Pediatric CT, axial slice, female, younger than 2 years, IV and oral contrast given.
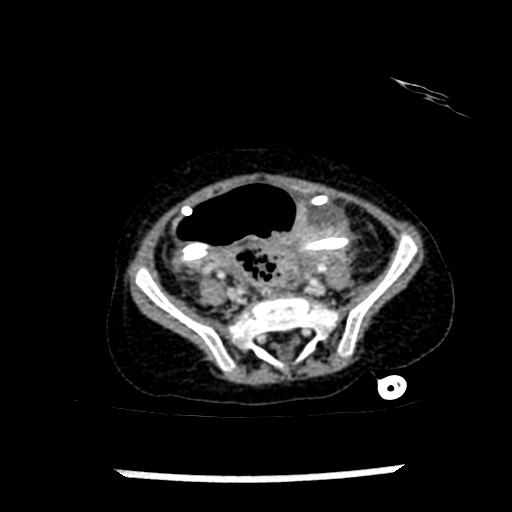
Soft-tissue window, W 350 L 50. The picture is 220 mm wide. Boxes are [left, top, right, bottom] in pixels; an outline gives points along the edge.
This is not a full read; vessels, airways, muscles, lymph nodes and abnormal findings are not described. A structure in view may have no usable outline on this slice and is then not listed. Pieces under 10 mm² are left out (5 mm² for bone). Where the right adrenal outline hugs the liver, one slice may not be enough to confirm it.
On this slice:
| Organ or tissue | Where |
|---|---|
| Small intestine | outline 308,197 321,198 343,209 353,233 354,250 351,263 338,260 327,265 320,261 316,264 311,277 307,281 303,281 302,265 296,251 295,241 303,214 300,201; about 6.4 cm² on this slice |
| Large intestine | outline 251,181 278,184 299,204 301,216 294,237 294,250 301,269 299,286 287,290 256,287 218,269 197,274 178,273 171,262 170,227 173,220 195,202; about 20.6 cm² on this slice |
| Skeleton | outline 142,268 147,271 160,292 176,309 191,320 207,326 214,331 219,338 225,352 234,364 230,370 224,370 220,366 210,347 195,330 158,305 138,285 136,282 136,276; outline 292,298 313,301 336,315 335,327 327,337 318,339 308,354 298,359 318,332 312,330 308,336 304,336 301,328 297,326 272,329 267,332 263,343 255,339 251,342 279,362 281,366 259,357 251,347 240,349 232,343 230,328 246,309 263,302; outline 403,236 408,236 411,239 416,247 415,252 400,274 366,310 361,318 351,353 346,356 342,356 338,352 338,348 344,336 350,312 367,298 383,281 392,266 |
| Outer skin contour | outline 244,148 291,149 338,162 375,182 407,207 431,237 451,279 451,317 435,346 398,367 367,371 327,395 281,401 244,403 154,395 139,389 121,373 108,346 107,316 117,276 116,251 128,220 147,194 182,164 211,152 |